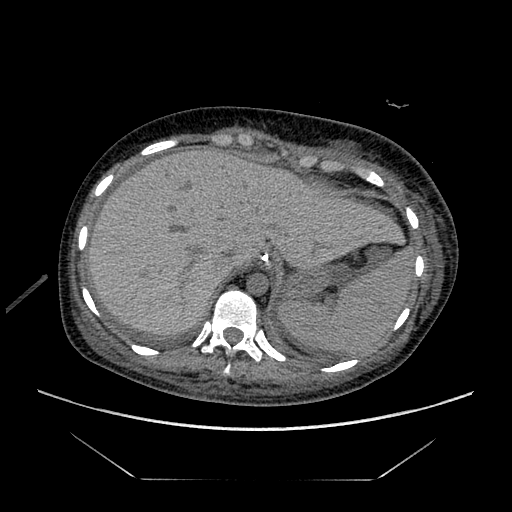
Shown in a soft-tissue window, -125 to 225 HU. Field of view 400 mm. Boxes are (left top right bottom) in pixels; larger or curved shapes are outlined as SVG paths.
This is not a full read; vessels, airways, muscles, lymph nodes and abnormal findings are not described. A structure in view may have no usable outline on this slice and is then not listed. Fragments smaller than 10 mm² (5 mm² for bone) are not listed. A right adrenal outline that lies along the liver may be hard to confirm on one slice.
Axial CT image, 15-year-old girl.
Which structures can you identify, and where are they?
Liver at outline M191 150L228 154L260 166L286 170L323 196L365 204L395 222L404 236V243L367 242L321 265L301 269L287 262L276 245L265 238L253 260L232 271L215 287L200 318L189 329L175 334H156L131 327L107 309L92 279L90 243L96 221L111 194L127 178L162 157Z. Vertebral canal: (223 327 243 343). Esophagus at (258 250 274 266). Spleen: outline M404 247L414 250L405 301L387 330L359 351L349 355L340 348L322 347L292 331L280 320L277 307L281 303L297 301L332 305L346 285L380 266Z. Stomach at (282 266 330 299). Bone at (78 227 87 248); (83 289 96 312); (96 176 111 194); (133 346 155 355); outline M168 141H171L173 143L172 145L164 149L152 153L143 152L147 147L153 144Z; outline M232 291L241 292L251 299L255 306V330L263 333L268 343L283 356V360L281 361L270 356L261 348L259 349L261 355L258 359H255L243 349H236L235 345L243 338L244 334L238 327L233 325L223 330V337L227 345L218 344L210 351L204 350L210 344L213 335L211 331L206 334L199 344L194 345L204 325L213 320L220 297Z; outline M350 360H354L355 363L348 368L338 371L325 370L326 368H329L341 362H346Z; (368 173 382 185); (395 309 409 327); (406 209 417 227); (416 257 423 275). Body surface (skin) at outline M211 106L282 110L359 126L392 140L425 169L453 220L457 238V270L449 296L435 321L413 352L393 371L361 389L332 399L301 405L251 407L186 399L157 391L93 363L72 345L60 311L58 257L64 224L82 182L101 156L136 128L169 114Z.